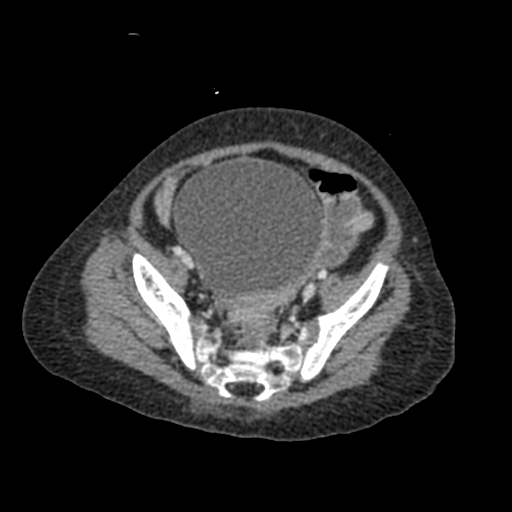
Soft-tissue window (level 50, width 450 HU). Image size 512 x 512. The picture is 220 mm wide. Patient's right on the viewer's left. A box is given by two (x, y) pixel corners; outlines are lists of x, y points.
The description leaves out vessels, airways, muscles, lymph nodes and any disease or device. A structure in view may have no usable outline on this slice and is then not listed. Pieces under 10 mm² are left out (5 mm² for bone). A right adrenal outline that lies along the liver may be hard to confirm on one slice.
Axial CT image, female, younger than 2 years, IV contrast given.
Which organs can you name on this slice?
Small intestine, large intestine, urinary bladder, rectum and uterus and cervix.
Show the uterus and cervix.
Outline (295, 283) (299, 284) (299, 290) (296, 296) (290, 301) (252, 307) (236, 307) (233, 305) (233, 302) (237, 299) (270, 295).
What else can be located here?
- Small intestine: outline (180, 170) (183, 170) (183, 172) (177, 182) (173, 193) (168, 217) (168, 227) (165, 227) (157, 217) (154, 204) (154, 195) (163, 182) (170, 175); outline (309, 166) (352, 173) (358, 180) (357, 197) (373, 215) (372, 226) (359, 234) (348, 258) (332, 268) (310, 269) (322, 239) (325, 209) (318, 191) (301, 169)
- Large intestine: (213, 296)-(274, 332)
- Urinary bladder: outline (241, 158) (263, 160) (298, 175) (317, 201) (321, 230) (315, 252) (299, 279) (264, 294) (218, 295) (202, 284) (192, 254) (178, 237) (174, 205) (181, 187) (194, 174) (214, 164)
- Rectum: (236, 336)-(258, 348)
- Bones: outline (135, 254) (145, 258) (183, 300) (189, 312) (187, 321) (195, 364) (193, 369) (187, 366) (180, 357) (165, 326) (138, 291) (133, 273); (196, 340)-(215, 361); outline (379, 263) (387, 266) (387, 269) (376, 298) (340, 337) (315, 375) (304, 379) (301, 366) (291, 371) (287, 370) (279, 359) (270, 359) (260, 367) (270, 376) (269, 386) (276, 391) (262, 400) (256, 398) (264, 391) (265, 386) (255, 380) (225, 382) (223, 387) (230, 395) (228, 397) (221, 395) (215, 385) (208, 383) (207, 380) (216, 374) (216, 369) (223, 370) (233, 364) (246, 363) (233, 359) (238, 352) (264, 353) (274, 348) (298, 346) (302, 365) (308, 350) (318, 340) (318, 318) (342, 306)
- Skin surface: outline (254, 106) (316, 113) (343, 124) (370, 143) (393, 168) (415, 201) (451, 296) (455, 347) (451, 366) (443, 380) (417, 404) (360, 430) (316, 439) (282, 441) (211, 433) (163, 421) (138, 413) (50, 372) (32, 354) (24, 337) (24, 303) (38, 271) (124, 176) (158, 144) (187, 124) (222, 110)